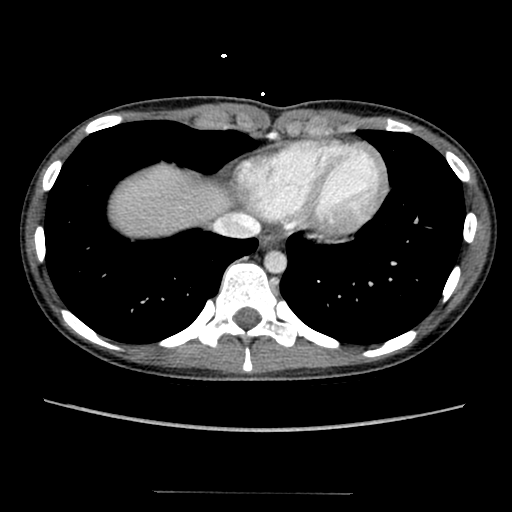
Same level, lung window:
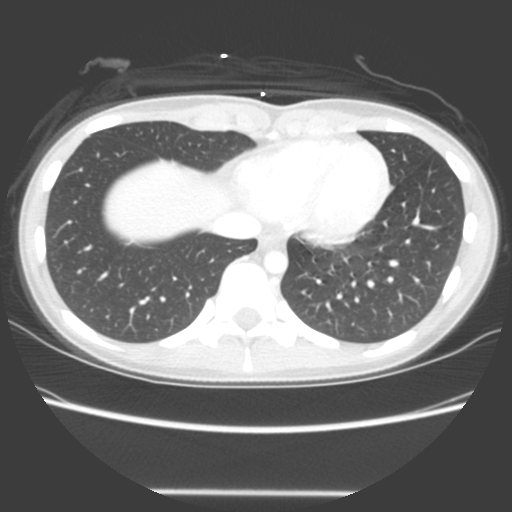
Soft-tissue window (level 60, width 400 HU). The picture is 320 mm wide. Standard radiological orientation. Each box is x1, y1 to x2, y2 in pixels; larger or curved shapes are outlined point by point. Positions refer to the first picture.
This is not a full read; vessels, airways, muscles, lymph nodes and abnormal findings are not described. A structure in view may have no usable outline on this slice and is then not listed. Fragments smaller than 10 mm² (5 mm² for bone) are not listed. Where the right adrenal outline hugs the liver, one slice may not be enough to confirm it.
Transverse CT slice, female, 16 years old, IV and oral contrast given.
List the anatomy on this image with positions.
[{"structure": "vertebral canal", "location": ["x1=235 y1=308 x2=258 y2=328"]},
{"structure": "right lung", "location": ["outline [154, 120, 176, 122, 192, 130, 233, 130, 248, 136, 255, 146, 228, 159, 214, 171, 201, 171, 161, 157, 132, 169, 117, 179, 105, 196, 103, 218, 106, 226, 127, 245, 160, 242, 198, 230, 235, 240, 253, 238, 257, 246, 225, 267, 215, 294, 205, 301, 188, 325, 155, 341, 131, 343, 99, 333, 64, 302, 48, 270, 44, 227, 50, 191, 62, 167, 85, 138, 120, 124]"]},
{"structure": "left lung", "location": ["outline [363, 130, 402, 132, 429, 145, 457, 177, 465, 211, 459, 248, 435, 304, 412, 327, 372, 343, 343, 341, 311, 327, 293, 311, 280, 290, 288, 267, 286, 243, 290, 237, 328, 250, 349, 244, 374, 218, 394, 188, 382, 154, 360, 134] with a hole [416, 214, 420, 218, 417, 226, 411, 223]"]},
{"structure": "heart", "location": ["outline [334, 136, 370, 145, 381, 157, 385, 168, 387, 185, 381, 203, 354, 231, 332, 236, 276, 225, 252, 214, 234, 195, 231, 175, 236, 162, 244, 155, 284, 141]"]},
{"structure": "esophagus", "location": ["x1=260 y1=231 x2=281 y2=248"]},
{"structure": "liver", "location": ["outline [155, 165, 166, 165, 200, 180, 222, 185, 233, 200, 233, 206, 206, 222, 162, 235, 137, 237, 121, 232, 112, 223, 109, 214, 115, 190, 129, 177]"]},
{"structure": "bone", "location": ["x1=34 y1=227 x2=45 y2=260", "outline [55, 161, 60, 162, 59, 171, 50, 188, 45, 190, 42, 185, 44, 174, 49, 166]", "outline [63, 310, 72, 314, 92, 330, 101, 340, 115, 346, 118, 349, 112, 349, 100, 345, 79, 334, 65, 321, 62, 315]", "outline [110, 115, 119, 116, 121, 119, 114, 125, 104, 127, 95, 131, 86, 131, 87, 126, 91, 122, 98, 118]", "outline [238, 263, 250, 263, 259, 268, 276, 302, 283, 301, 305, 325, 334, 339, 337, 346, 321, 346, 299, 334, 290, 346, 277, 342, 270, 335, 248, 335, 248, 331, 262, 319, 261, 314, 250, 306, 239, 308, 232, 316, 235, 324, 244, 332, 224, 332, 217, 338, 215, 346, 203, 343, 197, 337, 177, 346, 161, 345, 163, 340, 187, 328, 209, 300, 216, 305, 225, 274]", "x1=243 y1=348 x2=252 y2=371", "x1=269 y1=133 x2=275 y2=137", "outline [410, 331, 413, 331, 415, 335, 413, 339, 403, 347, 377, 356, 364, 355, 365, 352, 380, 348, 389, 340]", "x1=386 y1=119 x2=410 y2=131", "outline [456, 267, 459, 268, 460, 271, 458, 281, 449, 297, 444, 301, 444, 287, 450, 274]", "outline [447, 152, 451, 152, 465, 165, 469, 172, 468, 180, 464, 181, 456, 174, 446, 158]", "x1=464 y1=213 x2=476 y2=242"]},
{"structure": "body surface (skin)", "location": ["outline [174, 96, 230, 96, 275, 105, 312, 100, 358, 100, 409, 112, 444, 131, 473, 159, 487, 183, 495, 207, 497, 238, 493, 261, 471, 304, 440, 338, 411, 359, 381, 371, 336, 379, 283, 382, 171, 379, 122, 369, 80, 349, 50, 322, 26, 279, 20, 251, 20, 219, 26, 192, 50, 150, 84, 121, 124, 104]"]}]